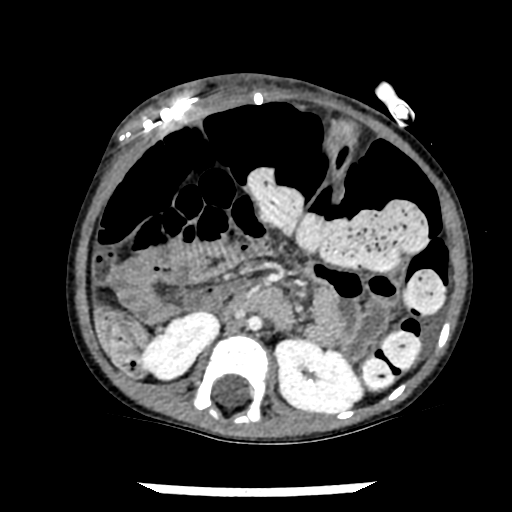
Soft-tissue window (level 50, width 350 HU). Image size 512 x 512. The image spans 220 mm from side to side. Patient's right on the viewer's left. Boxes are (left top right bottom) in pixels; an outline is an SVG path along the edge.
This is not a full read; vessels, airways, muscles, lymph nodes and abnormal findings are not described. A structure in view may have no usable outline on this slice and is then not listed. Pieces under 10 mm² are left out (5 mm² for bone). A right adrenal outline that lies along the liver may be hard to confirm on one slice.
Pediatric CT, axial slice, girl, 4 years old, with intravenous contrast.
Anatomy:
[{"structure": "spinal canal", "location": ["(212 373 251 407)"]},
{"structure": "stomach", "location": ["(328 119 357 179)"]},
{"structure": "duodenum", "location": ["outline M272 286H276L281 289L283 293V298L271 317L267 318L253 312L246 311L243 307H238L225 323H222L220 321L218 315L220 311L237 296L243 295L249 298L260 290Z"]},
{"structure": "small intestine", "location": ["outline M201 139L209 144L217 164L252 200L275 255L243 261L213 280L211 285L251 274L259 275L217 313L193 310L148 327L116 302L115 294L107 283L118 261V252L127 238L149 217L172 205L176 191L192 171Z", "(270 297 295 332)", "outline M308 259L347 272L390 275L397 283L402 308L396 322L353 366L338 349L324 348L302 336L310 321V303L315 289V284L301 274Z"]},
{"structure": "large intestine", "location": ["outline M268 100L290 101L322 116L336 182L374 139L384 137L418 163L439 195L442 234L451 252L447 303L440 312L425 321L421 349L410 371L379 393L367 391L355 367L363 355L396 325L402 314L404 299L396 278L391 273L335 267L284 239L263 220L252 198L218 162L210 143L203 137L195 146L190 171L173 193L170 205L147 217L123 241L103 288L108 304L129 314L147 330L148 340L140 356L145 370L142 378L133 379L122 373L108 358L96 336L90 294L91 246L100 214L116 183L134 161L163 135L223 108Z"]},
{"structure": "right kidney", "location": ["outline M197 311L212 314L217 319L220 328L215 338L196 356L192 364L181 375L169 380L160 379L144 368L141 359L147 346L158 335L164 333L167 325L173 319Z"]},
{"structure": "left kidney", "location": ["outline M290 338L310 341L323 352H338L362 385L363 397L350 409L340 413L307 411L291 405L280 392L278 366L274 355L276 345Z"]},
{"structure": "skeleton", "location": ["outline M235 336H243L256 342L265 352L267 359V369L263 379L264 390L259 402V418L255 421H235L237 418L247 415L254 401V388L245 377L238 373H224L212 382L209 395L210 404L207 407L198 409L194 404L215 347L219 342Z", "(210 410 216 416)", "(338 411 352 418)", "(389 385 404 399)", "(439 324 449 346)"]},
{"structure": "outer skin contour", "location": ["outline M231 73L292 78L352 97L375 109L415 136L457 200L467 229L472 265L471 296L461 332L449 358L430 385L406 408L381 423L346 435L305 443L260 445L213 439L159 423L123 404L97 380L76 345L66 301L69 247L82 204L112 135L130 112L152 96L186 82Z"]}]